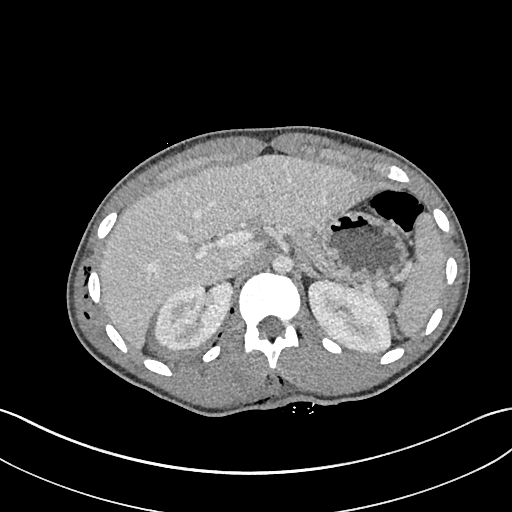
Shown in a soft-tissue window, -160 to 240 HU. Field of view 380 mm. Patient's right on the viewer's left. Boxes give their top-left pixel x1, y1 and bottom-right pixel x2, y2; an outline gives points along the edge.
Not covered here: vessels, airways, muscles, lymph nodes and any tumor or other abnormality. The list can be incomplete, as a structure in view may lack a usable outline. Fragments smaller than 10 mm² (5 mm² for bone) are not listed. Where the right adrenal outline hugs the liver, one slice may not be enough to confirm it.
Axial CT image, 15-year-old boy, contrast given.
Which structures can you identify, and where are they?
- Liver: outline [269, 154, 342, 168, 397, 187, 377, 189, 335, 213, 284, 235, 218, 277, 175, 289, 153, 312, 142, 345, 131, 345, 107, 313, 101, 283, 104, 250, 121, 215, 143, 196, 186, 176]
- Right kidney: outline [222, 282, 229, 282, 232, 287, 229, 305, 219, 327, 206, 341, 195, 348, 183, 350, 167, 349, 156, 341, 154, 334, 156, 315, 168, 297, 192, 284, 201, 285, 207, 292, 214, 285]
- Spinal canal: x1=260 y1=316 x2=282 y2=336
- Pancreas: outline [301, 232, 307, 232, 311, 234, 316, 240, 327, 260, 327, 263, 325, 265, 323, 265, 312, 257, 299, 243, 296, 238, 296, 234]; x1=374 y1=286 x2=398 y2=315
- Left kidney: outline [317, 281, 342, 284, 373, 297, 387, 315, 391, 335, 390, 345, 377, 353, 365, 353, 345, 347, 333, 340, 320, 326, 310, 308, 308, 287]
- Stomach: outline [348, 210, 376, 216, 399, 234, 405, 244, 407, 258, 403, 267, 393, 277, 375, 283, 361, 282, 325, 254, 318, 241, 319, 228, 332, 216]
- Large intestine: outline [383, 189, 396, 189, 409, 192, 425, 206, 426, 210, 420, 213, 416, 218, 412, 234, 408, 239, 406, 239, 390, 222, 375, 214, 367, 207, 366, 201, 368, 197]; outline [394, 312, 396, 313, 396, 320, 403, 335, 403, 337, 400, 339, 397, 339, 392, 335, 389, 319]
- Spleen: outline [425, 213, 431, 216, 439, 237, 444, 264, 443, 283, 439, 297, 426, 320, 416, 332, 406, 334, 398, 321, 398, 309, 414, 264, 416, 222, 419, 216]
- Skeleton: x1=88 y1=272 x2=100 y2=302; outline [111, 213, 115, 213, 116, 219, 110, 230, 101, 238, 98, 236, 99, 225, 104, 218]; outline [108, 324, 112, 326, 120, 335, 127, 349, 125, 352, 122, 351, 110, 339, 106, 332, 106, 326]; x1=144 y1=359 x2=171 y2=375; x1=203 y1=346 x2=219 y2=361; outline [261, 273, 288, 278, 299, 295, 299, 308, 289, 319, 283, 320, 276, 315, 269, 314, 255, 326, 258, 338, 266, 339, 271, 344, 276, 338, 285, 337, 286, 328, 289, 325, 295, 331, 297, 345, 284, 347, 273, 368, 270, 367, 267, 356, 261, 350, 246, 351, 247, 325, 240, 312, 239, 300, 242, 288, 248, 280]; x1=322 y1=338 x2=340 y2=353; outline [397, 348, 401, 348, 403, 350, 403, 353, 399, 358, 386, 364, 380, 362, 384, 354]; x1=388 y1=166 x2=408 y2=181; outline [438, 308, 442, 312, 441, 318, 434, 329, 427, 334, 425, 332, 427, 324, 432, 314]; x1=433 y1=209 x2=449 y2=231; x1=445 y1=258 x2=457 y2=283
- Outer skin contour: outline [281, 126, 313, 126, 357, 136, 399, 154, 426, 174, 449, 203, 463, 233, 469, 258, 467, 294, 457, 321, 435, 352, 408, 375, 375, 395, 335, 405, 295, 403, 228, 415, 203, 415, 125, 380, 90, 354, 76, 335, 68, 313, 66, 294, 70, 269, 84, 232, 101, 202, 121, 179, 146, 159, 178, 142, 209, 132]